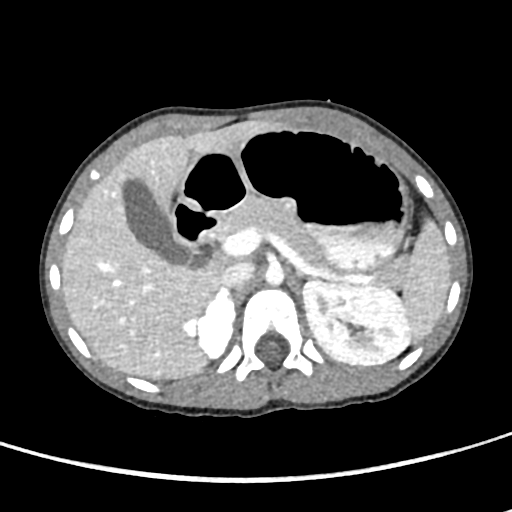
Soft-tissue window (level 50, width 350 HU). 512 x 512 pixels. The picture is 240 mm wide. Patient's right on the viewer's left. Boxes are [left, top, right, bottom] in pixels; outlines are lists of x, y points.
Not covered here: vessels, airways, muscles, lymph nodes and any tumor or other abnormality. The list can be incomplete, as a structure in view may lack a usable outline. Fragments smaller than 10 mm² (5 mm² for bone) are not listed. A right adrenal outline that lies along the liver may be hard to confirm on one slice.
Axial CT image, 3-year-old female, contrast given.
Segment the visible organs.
Liver: outline 247,120 285,125 254,133 238,152 214,150 195,155 181,176 166,210 141,178 132,176 122,184 123,218 130,235 169,267 198,272 212,263 213,254 217,251 232,260 221,271 219,286 208,305 182,327 205,354 205,367 186,377 162,380 132,375 109,366 79,333 64,296 62,255 82,205 93,188 134,148 164,136 202,133. Gallbladder: outline 131,179 140,180 151,192 169,221 173,239 182,247 192,252 205,254 208,257 209,262 206,266 201,269 192,269 171,265 136,239 126,219 123,199 124,187 126,182. Spleen at outline 422,212 427,213 436,223 444,239 449,262 449,286 443,310 436,324 424,339 412,344 402,293 414,246 422,229 420,215. The stomach is at outline 287,128 319,130 346,138 375,152 397,171 406,189 407,218 401,242 391,258 368,270 350,270 333,265 323,247 283,201 254,192 248,193 237,206 222,212 202,208 184,197 182,182 197,157 208,153 237,155 252,136. Pancreas: outline 250,194 282,203 320,246 324,256 323,264 321,266 314,265 280,235 258,226 239,229 221,242 215,240 214,237 223,225 220,214 236,209 245,202; outline 406,252 409,255 408,269 405,282 401,290 394,289 384,284 369,283 374,279 374,272 376,269 387,264. Duodenum: [168, 200, 220, 249]. The small intestine is at outline 223,287 228,287 231,290 236,307 236,322 227,347 220,357 212,363 208,360 208,356 202,346 185,327 193,318 202,315 208,309 214,295. The left kidney is at outline 311,280 380,286 391,290 399,299 407,322 408,342 405,348 391,359 374,365 353,365 330,357 316,342 306,316 303,289. Skeleton at [49, 265, 60, 289]; [59, 209, 73, 233]; [68, 328, 89, 357]; [128, 378, 157, 392]; [218, 345, 241, 372]; outline 263,290 279,290 293,302 301,337 299,353 311,365 309,375 296,367 288,368 283,364 290,353 290,343 270,324 254,344 253,352 263,366 250,370 242,380 237,379 237,369 245,357 242,342 244,312 250,299; [303, 340, 322, 362]; [399, 348, 421, 369]; [416, 176, 432, 197]; [445, 222, 456, 244]; [447, 282, 459, 311]. The outer skin contour is at outline 299,99 334,102 374,119 413,149 436,173 454,199 469,236 472,281 465,315 446,352 420,379 383,401 331,409 281,411 252,418 190,417 154,411 124,401 98,386 72,362 58,343 47,321 40,294 42,241 52,212 74,172 113,132 152,110 173,106 232,108.